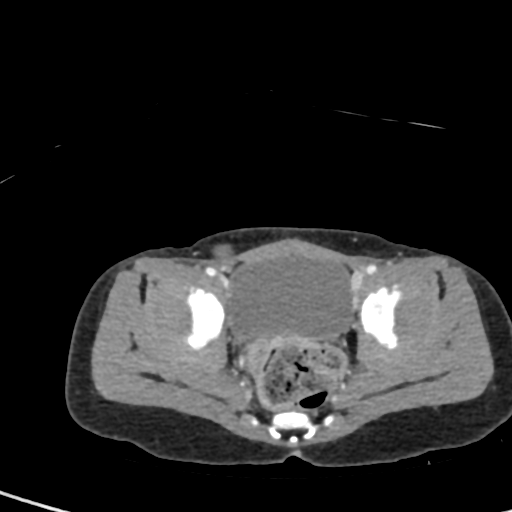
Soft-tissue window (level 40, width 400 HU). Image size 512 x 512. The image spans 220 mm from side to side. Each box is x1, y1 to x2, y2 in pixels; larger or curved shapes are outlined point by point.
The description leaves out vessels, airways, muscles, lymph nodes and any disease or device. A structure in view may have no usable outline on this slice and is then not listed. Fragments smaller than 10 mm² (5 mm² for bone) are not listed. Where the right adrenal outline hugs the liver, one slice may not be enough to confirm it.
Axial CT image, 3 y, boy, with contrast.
On this slice:
The bladder is at outline [277, 255, 325, 256, 343, 265, 353, 287, 354, 312, 350, 325, 342, 334, 332, 338, 240, 338, 234, 333, 228, 316, 232, 274, 251, 261]. The rectum is at outline [266, 338, 331, 344, 345, 353, 346, 365, 341, 380, 323, 405, 311, 411, 292, 409, 273, 412, 261, 404, 247, 363, 247, 351, 253, 341]. The gonad is at x1=211 y1=244 x2=233 y2=257. Bone at outline [198, 289, 205, 293, 210, 293, 215, 297, 222, 307, 223, 319, 217, 335, 209, 339, 204, 345, 194, 348, 187, 340, 188, 337, 193, 333, 193, 314, 188, 302, 188, 298]; outline [288, 412, 295, 412, 305, 415, 307, 421, 315, 428, 314, 433, 310, 437, 306, 438, 305, 435, 309, 429, 305, 426, 277, 425, 274, 429, 279, 434, 279, 437, 275, 438, 270, 433, 269, 430, 275, 425, 274, 418, 278, 414]; outline [381, 288, 385, 288, 388, 294, 391, 294, 394, 291, 399, 293, 399, 297, 393, 307, 393, 325, 391, 329, 396, 338, 396, 344, 391, 348, 386, 344, 381, 343, 372, 333, 367, 332, 362, 323, 361, 312, 364, 301, 371, 293, 374, 294]. The body surface (skin) is at outline [258, 226, 366, 232, 445, 254, 480, 273, 510, 307, 510, 421, 462, 447, 392, 463, 342, 468, 319, 467, 300, 461, 263, 466, 182, 463, 156, 457, 129, 444, 96, 435, 81, 426, 66, 402, 66, 365, 76, 318, 97, 279, 117, 262, 139, 252, 180, 246, 218, 232].